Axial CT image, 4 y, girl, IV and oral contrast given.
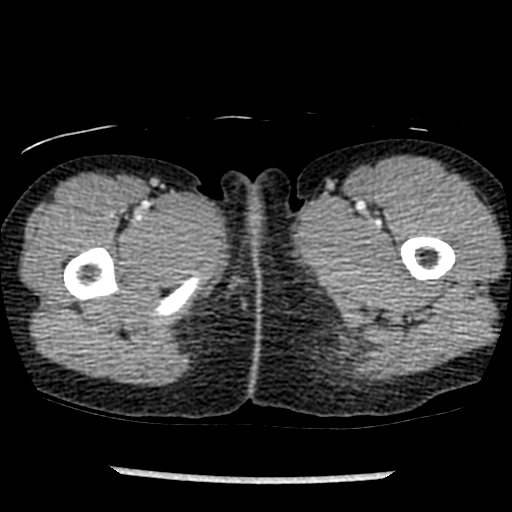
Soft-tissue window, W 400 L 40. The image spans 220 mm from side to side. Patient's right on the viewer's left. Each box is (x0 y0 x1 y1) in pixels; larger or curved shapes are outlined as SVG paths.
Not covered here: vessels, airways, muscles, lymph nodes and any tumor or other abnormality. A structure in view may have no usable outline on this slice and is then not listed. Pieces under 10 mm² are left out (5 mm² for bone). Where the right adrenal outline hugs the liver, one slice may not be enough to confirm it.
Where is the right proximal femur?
At (64 248 115 298).
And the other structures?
Other bones: outline M192 278L196 279L195 287L186 298L185 302L175 311L169 314L161 313L158 308L162 304V301L182 286L184 282Z; (401 236 455 279)
Skin surface: outline M406 137L439 142L475 159L496 179L510 208L507 212L511 240L507 299L510 304L487 363L468 385L411 411L382 417H317L250 406L225 415L199 419L117 418L60 401L43 391L30 375L1 304L4 300L0 271L1 219L22 193L51 168L81 156L130 154L170 162L187 170L202 183L213 186L232 174L268 170L295 172L340 148Z